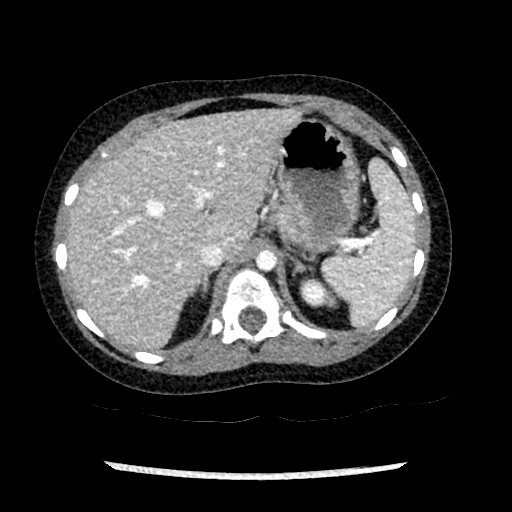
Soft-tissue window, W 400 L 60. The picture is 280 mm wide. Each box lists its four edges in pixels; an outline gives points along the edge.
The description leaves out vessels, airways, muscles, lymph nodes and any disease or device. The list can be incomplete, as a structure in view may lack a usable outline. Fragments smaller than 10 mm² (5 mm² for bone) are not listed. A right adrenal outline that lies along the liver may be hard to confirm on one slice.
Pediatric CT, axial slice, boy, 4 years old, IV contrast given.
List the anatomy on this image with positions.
- Liver: outline (268, 108) (294, 108) (301, 115) (286, 128) (277, 142) (259, 217) (251, 236) (221, 264) (202, 274) (199, 284) (182, 304) (175, 326) (162, 346) (134, 349) (107, 334) (80, 303) (68, 262) (70, 223) (84, 184) (119, 150) (155, 128) (205, 116); 100.7 cm²
- Right adrenal gland: outline (212, 268) (219, 269) (212, 271) (208, 275) (207, 290) (205, 295) (202, 296) (200, 293) (202, 279) (205, 273)
- Spinal canal: left=239, top=307, right=265, bottom=332
- Stomach: outline (306, 117) (328, 122) (347, 139) (359, 176) (359, 208) (353, 226) (336, 247) (319, 252) (305, 247) (300, 221) (283, 194) (276, 173) (280, 140) (296, 120); 25.2 cm²
- Pancreas: left=277, top=203, right=302, bottom=245; 2.3 cm²
- Left adrenal gland: left=286, top=253, right=305, bottom=276
- Left kidney: left=299, top=278, right=339, bottom=310; 2.7 cm²
- Spleen: outline (374, 157) (386, 162) (413, 207) (414, 257) (409, 277) (393, 303) (373, 321) (354, 326) (349, 319) (349, 303) (327, 284) (321, 265) (331, 256) (360, 258) (380, 232) (378, 200) (368, 177) (368, 163); 23.1 cm²
- Bones: left=55, top=244, right=67, bottom=269; left=64, top=184, right=78, bottom=205; left=77, top=309, right=103, bottom=336; left=135, top=351, right=162, bottom=363; left=212, top=319, right=221, bottom=333; outline (245, 270) (259, 274) (267, 282) (278, 304) (278, 323) (282, 330) (276, 336) (268, 336) (260, 340) (239, 337) (229, 343) (225, 343) (222, 340) (225, 324) (222, 310) (226, 302) (228, 288) (234, 277) with a hole (248, 304) (259, 307) (267, 316) (265, 324) (253, 337) (242, 329) (238, 323) (239, 311); outline (287, 311) (296, 321) (310, 328) (323, 332) (325, 336) (321, 338) (310, 338) (302, 334) (282, 319) (283, 314); left=375, top=308, right=396, bottom=329; left=392, top=148, right=406, bottom=166; left=412, top=192, right=422, bottom=212; left=413, top=250, right=424, bottom=275
- Skin surface: outline (276, 74) (328, 76) (362, 86) (393, 110) (421, 147) (443, 190) (451, 227) (449, 278) (435, 315) (397, 358) (372, 373) (348, 381) (259, 383) (187, 395) (150, 393) (113, 381) (91, 367) (64, 340) (48, 315) (38, 286) (34, 259) (36, 221) (60, 154) (87, 116) (109, 100) (136, 88) (177, 80) (231, 80)